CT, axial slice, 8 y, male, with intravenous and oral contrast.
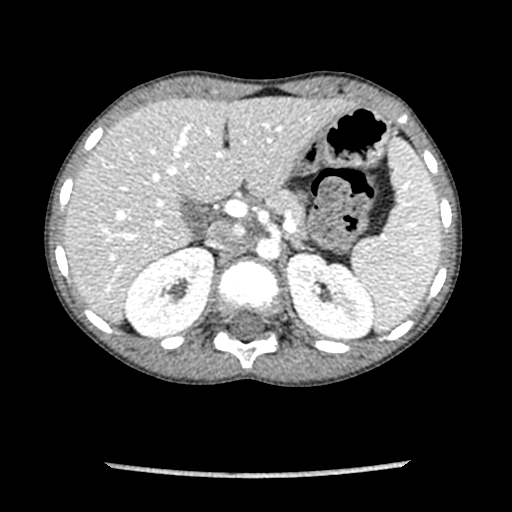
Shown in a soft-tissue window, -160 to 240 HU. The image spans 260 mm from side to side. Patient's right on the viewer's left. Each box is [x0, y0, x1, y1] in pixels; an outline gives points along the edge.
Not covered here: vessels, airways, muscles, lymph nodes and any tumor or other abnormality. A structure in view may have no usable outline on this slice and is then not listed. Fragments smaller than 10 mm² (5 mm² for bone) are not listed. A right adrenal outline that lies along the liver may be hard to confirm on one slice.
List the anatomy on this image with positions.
Liver: outline 290,97 346,97 348,100 307,142 283,182 273,191 257,194 239,189 215,199 182,193 179,205 189,230 187,241 146,261 137,270 124,293 120,321 111,321 91,307 70,272 65,231 78,183 108,132 134,112 161,102
Right kidney: outline 189,248 206,250 212,256 207,298 200,315 186,327 165,335 147,337 140,334 125,315 130,287 139,273 149,265
Gallbladder: outline 188,197 197,201 204,213 205,228 199,235 194,235 191,232 189,221 185,214 183,201
Spinal canal: outline 243,309 250,309 256,311 260,315 262,320 261,330 252,337 242,336 235,328 233,322 235,314
Pancreas: outline 277,191 297,193 304,202 305,216 302,219 299,218 292,207 288,207 279,212 271,209 267,205 266,201 271,194
Left kidney: outline 302,254 314,255 329,264 343,266 356,277 369,300 372,313 372,322 367,333 352,339 339,339 314,329 302,318 292,299 288,275 290,261
Stomach: outline 353,101 368,104 391,123 391,135 377,164 369,168 329,165 303,175 291,175 298,158 313,138 346,104
Large intestine: outline 329,168 355,169 372,174 379,188 379,196 363,231 356,242 344,251 322,245 314,236 310,224 312,198 309,180 314,173
Spleen: outline 394,138 407,141 431,181 439,205 440,242 433,272 408,315 377,333 372,299 351,257 359,243 377,236 384,229 392,214 394,187 388,145
Bones: [55, 246, 67, 275]; [60, 180, 72, 204]; [85, 128, 102, 149]; [86, 310, 110, 332]; [162, 335, 182, 349]; outline 221,332 226,334 230,339 236,340 243,344 248,344 259,340 267,340 273,337 276,341 275,349 273,351 268,351 259,354 255,357 249,367 243,367 237,356 231,352 221,350 216,347 214,339; outline 250,261 260,264 271,273 275,280 277,291 268,302 263,301 259,305 253,305 246,302 240,305 233,297 226,297 219,286 221,278 227,270 240,262; [316, 340, 347, 353]; [388, 321, 411, 339]; [424, 151, 437, 172]; [430, 268, 445, 296]; [440, 200, 451, 227]
Skin surface: outline 186,70 244,78 276,78 312,71 346,72 382,86 411,108 449,168 461,212 461,259 455,285 437,319 418,340 369,371 325,385 289,387 250,380 194,385 159,379 127,365 100,347 71,319 52,285 44,250 46,209 58,171 85,128 119,96 154,78